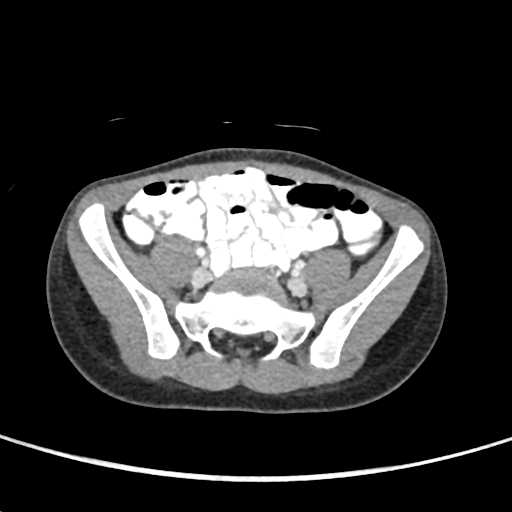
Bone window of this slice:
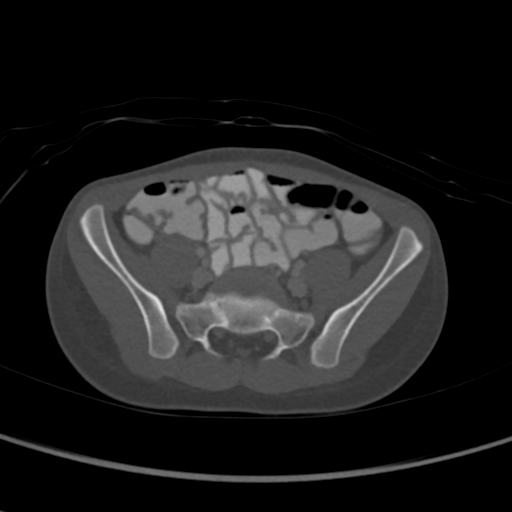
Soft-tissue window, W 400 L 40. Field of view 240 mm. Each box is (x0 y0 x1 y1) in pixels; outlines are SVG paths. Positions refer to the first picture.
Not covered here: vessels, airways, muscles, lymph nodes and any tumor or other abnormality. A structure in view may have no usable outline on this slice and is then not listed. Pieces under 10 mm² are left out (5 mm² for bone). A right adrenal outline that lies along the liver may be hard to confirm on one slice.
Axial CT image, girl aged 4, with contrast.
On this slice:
Small intestine: outline M247 165L302 180L334 183L338 190L331 213L339 234L337 242L330 247L301 253L291 262L286 273L274 265L265 264L235 268L215 276L209 266L204 240L207 206L200 195L198 181L211 174Z
Large intestine: outline M178 177L189 178L194 182L197 194L204 205L203 239L191 240L172 233L148 245L133 242L126 234L122 222L125 205L147 182Z; (333 187 382 259)
Bones: outline M96 203L103 206L110 239L127 270L161 300L167 321L179 343L175 353L167 359L153 357L148 352L146 327L136 302L121 280L91 248L82 232L79 220L86 209Z; outline M208 292H235L245 297L261 295L288 310L310 313L314 323L301 342L283 349L272 359L264 358L278 344V336L273 331L267 329L237 333L222 327H213L207 332V338L210 348L219 355L217 356L208 352L199 341L189 337L175 314L179 303L196 304Z; outline M402 226L409 227L415 233L423 245L422 250L374 296L359 315L343 342L337 364L329 368L317 367L310 360L312 343L321 333L332 312L359 295L374 280L386 262Z
Skin surface: outline M224 147L298 152L387 188L407 198L426 214L439 239L445 264V314L439 334L425 359L393 391L355 409L331 414L158 409L133 405L107 395L87 381L68 359L50 320L46 272L54 236L71 201L82 189L103 178Z